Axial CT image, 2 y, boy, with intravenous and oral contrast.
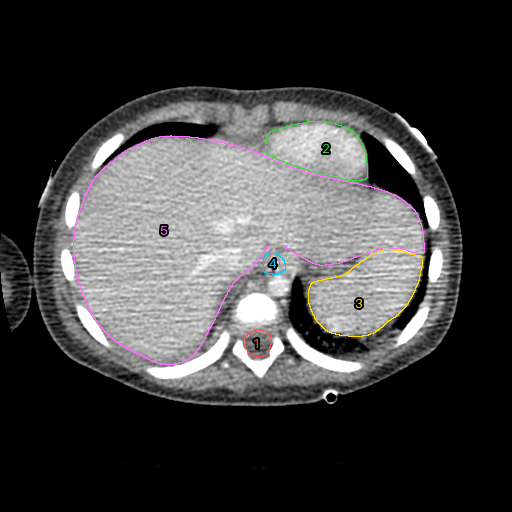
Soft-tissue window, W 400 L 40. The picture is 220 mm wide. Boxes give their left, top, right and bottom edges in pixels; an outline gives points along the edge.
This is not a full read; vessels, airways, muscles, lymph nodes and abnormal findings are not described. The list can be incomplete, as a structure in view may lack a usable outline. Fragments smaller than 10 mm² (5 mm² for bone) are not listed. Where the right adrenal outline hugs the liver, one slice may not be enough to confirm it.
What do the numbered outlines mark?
1: spinal canal
2: heart
3: spleen
4: esophagus
5: liver
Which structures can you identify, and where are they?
[{"structure": "spinal canal", "location": ["left=243, top=330, right=271, bottom=357"]},
{"structure": "right lung", "location": ["outline (168, 123) (196, 124) (199, 126) (209, 128) (211, 131) (207, 135) (202, 136) (166, 133) (147, 137) (134, 143) (128, 144) (130, 140) (143, 130) (158, 124)", "outline (233, 284) (235, 284) (239, 288) (239, 295) (231, 310) (230, 320) (226, 326) (219, 327) (213, 333) (213, 337) (204, 344) (205, 335) (211, 326) (212, 319) (215, 313) (215, 308) (219, 301) (219, 297) (225, 289)"]},
{"structure": "left lung", "location": ["outline (299, 295) (303, 301) (303, 309) (313, 324) (317, 324) (336, 338) (343, 340) (356, 339) (363, 346) (353, 351) (330, 353) (321, 351) (310, 345) (304, 339) (302, 332) (294, 325) (290, 318) (290, 308) (292, 302)", "outline (365, 135) (375, 139) (407, 173) (417, 189) (422, 206) (421, 210) (417, 209) (402, 195) (378, 184) (372, 177) (368, 149) (364, 140)"]},
{"structure": "heart", "location": ["outline (309, 121) (331, 122) (352, 130) (360, 139) (365, 151) (367, 177) (362, 180) (347, 180) (324, 175) (266, 154) (266, 137) (270, 131)"]},
{"structure": "esophagus", "location": ["left=263, top=253, right=285, bottom=274"]},
{"structure": "liver", "location": ["outline (170, 135) (233, 144) (306, 172) (394, 194) (417, 213) (424, 251) (416, 253) (383, 247) (339, 263) (319, 265) (282, 245) (271, 245) (232, 284) (196, 352) (175, 364) (154, 362) (116, 342) (93, 317) (76, 275) (73, 239) (82, 201) (94, 177) (125, 150) (151, 138)"]},
{"structure": "spleen", "location": ["outline (383, 249) (402, 250) (422, 257) (419, 280) (406, 306) (368, 335) (339, 335) (325, 330) (314, 318) (308, 303) (310, 284) (342, 275)"]},
{"structure": "bones", "location": ["left=60, top=249, right=74, bottom=280", "left=65, top=192, right=79, bottom=227", "left=77, top=305, right=108, bottom=345", "left=92, top=134, right=123, bottom=167", "outline (224, 332) (228, 334) (228, 340) (225, 347) (220, 356) (205, 367) (178, 378) (159, 378) (148, 371) (149, 368) (154, 367) (168, 367) (180, 365) (199, 357) (213, 346)", "outline (276, 337) (281, 342) (283, 349) (274, 358) (261, 376) (257, 375) (233, 352) (233, 347) (239, 340) (241, 341) (250, 359) (264, 360) (270, 356) (269, 351) (273, 345) (273, 340)", "left=236, top=294, right=277, bottom=324", "outline (290, 329) (306, 345) (312, 349) (334, 359) (358, 363) (360, 367) (352, 371) (342, 372) (328, 369) (315, 364) (301, 355) (293, 346) (287, 335)", "left=386, top=140, right=414, bottom=173", "left=397, top=307, right=428, bottom=344", "left=424, top=196, right=439, bottom=228", "left=429, top=249, right=442, bottom=281"]},
{"structure": "skin surface", "location": ["outline (186, 86) (248, 89) (303, 86) (337, 90) (393, 112) (421, 134) (450, 189) (462, 239) (461, 277) (453, 317) (443, 338) (429, 353) (367, 387) (310, 403) (267, 407) (194, 404) (139, 391) (78, 363) (58, 346) (36, 317) (16, 316) (4, 307) (1, 303) (1, 238) (20, 244) (31, 238) (43, 190) (71, 147) (90, 127) (120, 106) (146, 94)"]}]